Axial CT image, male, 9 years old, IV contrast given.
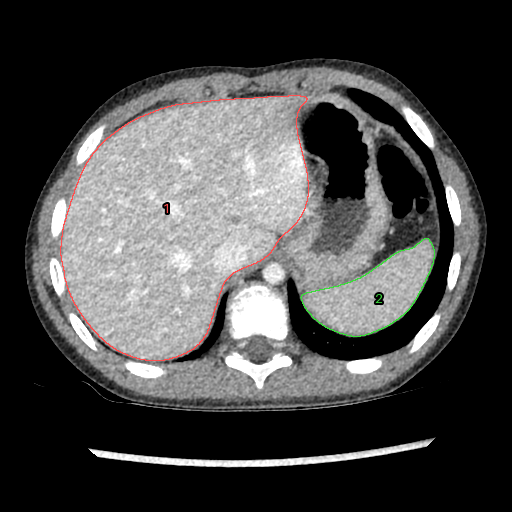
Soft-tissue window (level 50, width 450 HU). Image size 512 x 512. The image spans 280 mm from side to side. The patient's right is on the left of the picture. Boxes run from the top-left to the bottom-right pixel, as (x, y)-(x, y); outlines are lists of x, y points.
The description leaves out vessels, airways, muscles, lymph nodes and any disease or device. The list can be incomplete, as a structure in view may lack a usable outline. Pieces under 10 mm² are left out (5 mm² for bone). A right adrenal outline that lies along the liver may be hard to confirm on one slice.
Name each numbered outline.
1: liver
2: spleen
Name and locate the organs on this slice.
| Organ or tissue | Where |
|---|---|
| Liver | outline (288, 95) (307, 98) (296, 118) (308, 180) (307, 201) (297, 222) (267, 256) (234, 272) (224, 282) (207, 333) (193, 349) (169, 359) (145, 360) (110, 346) (90, 327) (74, 304) (60, 255) (62, 229) (70, 201) (92, 153) (128, 122) (160, 108) (219, 99) |
| Right lung | outline (222, 303) (224, 306) (223, 321) (221, 324) (221, 328) (213, 342) (209, 346) (204, 347) (206, 341) (212, 333) (218, 315) (218, 311) |
| Spinal canal | (242, 335)-(273, 363) |
| Stomach | outline (317, 96) (342, 102) (365, 125) (386, 212) (383, 232) (368, 262) (356, 274) (340, 279) (319, 279) (307, 275) (291, 265) (280, 249) (282, 243) (300, 227) (310, 198) (309, 173) (298, 130) (298, 117) (304, 106) |
| Left lung | outline (354, 90) (366, 92) (391, 107) (431, 153) (451, 219) (453, 242) (441, 298) (413, 336) (396, 349) (344, 359) (320, 353) (300, 338) (290, 316) (289, 284) (292, 283) (304, 312) (318, 326) (342, 338) (368, 338) (399, 322) (414, 307) (432, 275) (442, 237) (438, 198) (426, 164) (393, 123) (375, 117) (354, 99) (351, 95) |
| Spleen | outline (424, 238) (429, 239) (434, 249) (430, 271) (410, 308) (389, 325) (365, 335) (346, 335) (325, 327) (304, 307) (302, 294) (359, 278) (394, 253) (411, 248) |
| Large intestine | outline (383, 141) (397, 144) (407, 150) (421, 170) (431, 197) (431, 207) (425, 215) (405, 222) (397, 221) (390, 216) (376, 162) (376, 149) (378, 144) |
| Bones | (50, 259)-(64, 293); (51, 200)-(66, 235); outline (72, 314) (75, 315) (81, 321) (91, 335) (95, 343) (94, 348) (87, 345) (73, 328) (70, 321) (70, 316); outline (99, 128) (102, 128) (102, 134) (98, 144) (86, 159) (82, 162) (79, 162) (77, 160) (77, 154) (79, 149) (89, 135); (126, 362)-(163, 377); outline (233, 353) (237, 353) (249, 362) (257, 365) (268, 362) (276, 354) (281, 354) (288, 357) (291, 362) (287, 366) (280, 367) (269, 373) (264, 379) (263, 384) (260, 387) (258, 387) (251, 376) (227, 364) (226, 358); (230, 286)-(287, 339); (347, 359)-(381, 373); outline (406, 108) (414, 112) (425, 124) (433, 139) (432, 145) (427, 145) (416, 134) (404, 113) (404, 110); outline (434, 316) (439, 317) (439, 320) (434, 331) (418, 349) (413, 351) (412, 345) (416, 335) (424, 325); (446, 187)-(461, 224); (448, 254)-(459, 287) |
| Skin surface | outline (312, 58) (359, 62) (396, 78) (436, 120) (465, 161) (483, 206) (486, 238) (475, 290) (458, 329) (442, 350) (400, 388) (383, 397) (347, 405) (275, 411) (198, 411) (140, 405) (106, 391) (77, 369) (55, 345) (38, 318) (28, 290) (25, 272) (28, 227) (38, 197) (56, 163) (91, 115) (110, 97) (135, 82) (183, 68) (255, 67) |